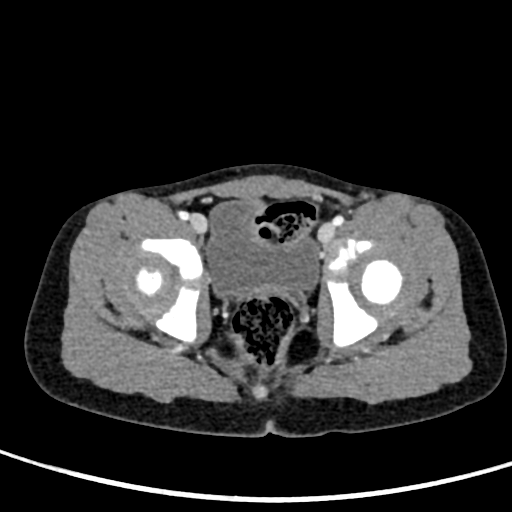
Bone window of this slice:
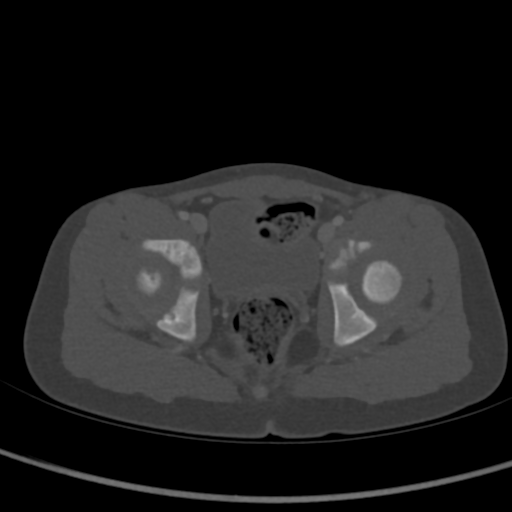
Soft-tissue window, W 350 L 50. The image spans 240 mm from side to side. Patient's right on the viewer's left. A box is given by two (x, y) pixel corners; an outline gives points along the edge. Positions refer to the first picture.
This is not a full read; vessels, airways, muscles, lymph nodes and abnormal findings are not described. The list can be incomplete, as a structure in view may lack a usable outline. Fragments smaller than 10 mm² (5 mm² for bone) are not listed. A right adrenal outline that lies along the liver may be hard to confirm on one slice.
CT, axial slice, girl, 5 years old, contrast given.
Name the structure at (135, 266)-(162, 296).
Right femoral head.
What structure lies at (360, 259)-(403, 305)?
Left femoral head.
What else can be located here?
- Large intestine: (253, 199)-(318, 245)
- Urinary bladder: outline (233, 200) (262, 201) (251, 218) (253, 238) (258, 243) (287, 247) (305, 237) (317, 243) (319, 267) (313, 289) (300, 290) (270, 283) (224, 295) (214, 291) (206, 255) (210, 210) (220, 202)
- Rectum: outline (257, 293) (283, 296) (293, 304) (298, 313) (297, 326) (283, 360) (267, 371) (252, 364) (239, 352) (229, 326) (232, 308) (240, 300)
- Other bones: outline (147, 239) (183, 239) (188, 241) (195, 248) (199, 256) (202, 268) (201, 273) (192, 279) (182, 277) (178, 265) (169, 261) (160, 253) (146, 250) (142, 247) (142, 243); outline (183, 287) (198, 292) (195, 306) (195, 337) (191, 341) (186, 341) (175, 337) (160, 329) (156, 324) (156, 322) (161, 319) (164, 314) (169, 312) (176, 303) (180, 290); outline (328, 282) (345, 283) (347, 285) (347, 289) (358, 307) (376, 321) (377, 324) (372, 331) (347, 345) (339, 346) (334, 342) (334, 308) (328, 288); outline (350, 239) (352, 239) (355, 242) (367, 241) (371, 245) (369, 248) (361, 252) (359, 252) (356, 249) (354, 251) (355, 256) (353, 258) (347, 259) (343, 267) (336, 270) (331, 269) (329, 267) (330, 264) (339, 256) (341, 248) (346, 249) (348, 247) (348, 240)
- Skin surface: outline (255, 163) (300, 166) (357, 184) (426, 198) (456, 212) (479, 242) (510, 339) (510, 358) (495, 388) (481, 400) (434, 419) (378, 431) (316, 437) (222, 437) (171, 431) (97, 415) (47, 394) (28, 367) (24, 337) (46, 257) (68, 218) (83, 206) (117, 192)